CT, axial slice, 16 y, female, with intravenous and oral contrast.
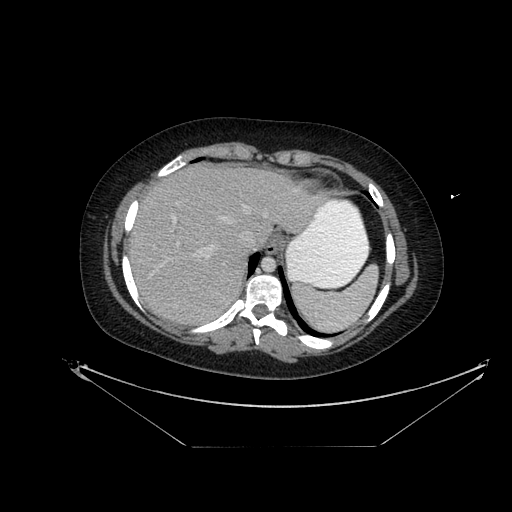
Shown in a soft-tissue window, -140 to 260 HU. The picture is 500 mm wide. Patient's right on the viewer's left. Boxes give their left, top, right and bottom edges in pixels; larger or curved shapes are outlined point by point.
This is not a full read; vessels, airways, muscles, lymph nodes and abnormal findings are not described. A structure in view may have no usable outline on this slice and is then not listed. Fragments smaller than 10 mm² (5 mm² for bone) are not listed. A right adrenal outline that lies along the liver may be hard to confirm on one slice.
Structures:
The vertebral canal is at outline (258, 304) (264, 305) (268, 309) (267, 313) (261, 317) (257, 317) (252, 312) (252, 308). Right lung: outline (255, 254) (259, 258) (257, 260) (255, 268) (250, 272) (248, 270) (248, 263) (251, 257). Esophagus: outline (273, 235) (283, 236) (284, 246) (278, 254) (269, 255) (265, 253) (264, 245). Liver: outline (197, 164) (269, 170) (287, 177) (311, 194) (330, 196) (316, 207) (300, 231) (291, 233) (275, 223) (267, 240) (247, 256) (241, 290) (233, 303) (210, 321) (184, 326) (158, 316) (145, 305) (132, 272) (129, 245) (139, 206) (147, 194) (174, 172). The spleen is at outline (372, 263) (378, 267) (376, 288) (366, 309) (355, 322) (334, 332) (322, 331) (308, 322) (292, 294) (291, 285) (293, 283) (301, 283) (321, 292) (340, 292) (350, 286). Stomach: outline (332, 198) (349, 200) (361, 213) (368, 240) (368, 255) (364, 263) (347, 284) (338, 288) (315, 287) (301, 281) (290, 281) (285, 262) (288, 242) (308, 226) (317, 208). Bone at outline (124, 257) (127, 258) (130, 265) (130, 270) (137, 290) (137, 300) (140, 307) (130, 294) (124, 278) (122, 268); outline (134, 201) (137, 202) (138, 207) (132, 227) (128, 230) (125, 227) (125, 217) (129, 207); outline (180, 156) (179, 160) (184, 163) (182, 166) (165, 175) (158, 174) (166, 165); outline (256, 276) (274, 277) (279, 282) (281, 298) (279, 304) (272, 310) (270, 310) (264, 302) (255, 304) (252, 307) (251, 312) (258, 320) (270, 313) (273, 314) (277, 320) (281, 320) (285, 324) (287, 330) (285, 335) (278, 333) (271, 326) (254, 324) (249, 318) (240, 315) (245, 309) (244, 306) (239, 309) (233, 318) (225, 325) (205, 332) (195, 331) (200, 326) (212, 322) (223, 315) (236, 301) (241, 300) (244, 303) (246, 301) (247, 285) (250, 280); left=253, top=328, right=260, bottom=343; outline (306, 335) (320, 339) (325, 339) (330, 342) (330, 345) (328, 347) (319, 349) (307, 346) (300, 339) (301, 336); outline (370, 184) (373, 185) (379, 192) (383, 202) (382, 205) (378, 204) (370, 194); outline (386, 285) (388, 286) (388, 291) (385, 299) (377, 313) (371, 319) (369, 319) (369, 311) (376, 298); outline (389, 234) (393, 240) (395, 248) (395, 257) (391, 263) (387, 260) (386, 254) (386, 239). Body surface (skin) at outline (216, 116) (336, 126) (374, 142) (399, 162) (425, 197) (443, 250) (441, 291) (434, 308) (420, 325) (362, 363) (304, 379) (253, 379) (195, 369) (126, 345) (99, 327) (84, 298) (79, 259) (80, 227) (93, 189) (122, 155) (146, 138) (176, 124).